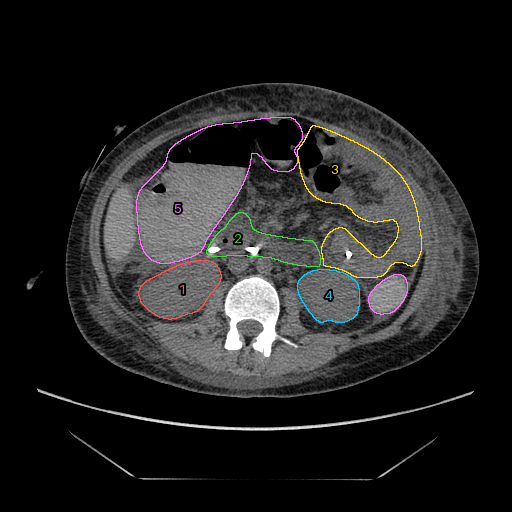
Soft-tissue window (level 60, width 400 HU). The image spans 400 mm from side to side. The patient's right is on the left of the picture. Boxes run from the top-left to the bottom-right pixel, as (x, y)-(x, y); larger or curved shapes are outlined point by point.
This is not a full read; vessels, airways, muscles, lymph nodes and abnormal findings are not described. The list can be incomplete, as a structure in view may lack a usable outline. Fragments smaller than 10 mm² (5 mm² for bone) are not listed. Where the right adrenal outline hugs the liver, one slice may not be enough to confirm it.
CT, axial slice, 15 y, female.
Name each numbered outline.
1: right kidney
2: duodenum
3: small intestine
4: left kidney
5: large intestine
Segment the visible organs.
Liver: (104, 188)-(134, 258)
Large intestine: outline (270, 117) (291, 117) (301, 128) (302, 139) (294, 150) (297, 156) (294, 168) (289, 171) (273, 170) (260, 156) (252, 153) (241, 188) (201, 251) (170, 263) (151, 260) (140, 244) (136, 199) (141, 187) (165, 162) (169, 149) (207, 126); (368, 274)-(407, 314)
Right kidney: outline (194, 260) (208, 260) (215, 263) (221, 274) (218, 285) (197, 311) (168, 319) (155, 315) (141, 303) (138, 291) (146, 280) (178, 264)
Duodenum: outline (238, 212) (245, 213) (249, 217) (252, 227) (259, 232) (312, 240) (319, 251) (319, 266) (297, 265) (261, 256) (208, 255) (206, 250) (212, 239)
Small intestine: outline (312, 125) (368, 148) (401, 175) (413, 197) (419, 221) (421, 251) (414, 265) (395, 262) (377, 277) (356, 277) (323, 265) (321, 246) (333, 229) (345, 228) (372, 254) (380, 257) (395, 240) (398, 227) (392, 219) (367, 221) (345, 205) (322, 201) (308, 191) (300, 173) (297, 149)
Left kidney: outline (317, 269) (343, 272) (357, 282) (359, 306) (357, 314) (353, 318) (344, 322) (331, 320) (320, 322) (308, 311) (298, 294) (297, 283) (304, 274)
Bones: outline (254, 277) (266, 281) (274, 289) (279, 304) (274, 327) (275, 337) (267, 356) (253, 346) (263, 326) (259, 321) (250, 317) (242, 319) (236, 324) (241, 346) (238, 349) (227, 349) (225, 346) (231, 319) (225, 309) (228, 293) (242, 280)
Skin surface: outline (269, 82) (316, 86) (360, 100) (400, 124) (428, 150) (461, 197) (475, 233) (479, 269) (467, 310) (452, 332) (422, 358) (357, 385) (326, 393) (241, 399) (187, 391) (122, 369) (85, 339) (68, 299) (66, 249) (86, 176) (123, 136) (163, 112) (217, 90)